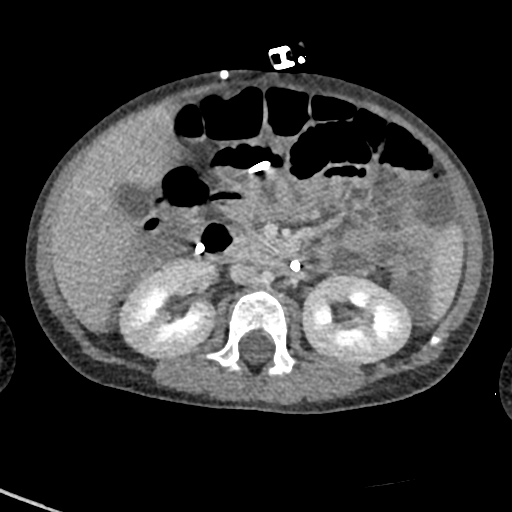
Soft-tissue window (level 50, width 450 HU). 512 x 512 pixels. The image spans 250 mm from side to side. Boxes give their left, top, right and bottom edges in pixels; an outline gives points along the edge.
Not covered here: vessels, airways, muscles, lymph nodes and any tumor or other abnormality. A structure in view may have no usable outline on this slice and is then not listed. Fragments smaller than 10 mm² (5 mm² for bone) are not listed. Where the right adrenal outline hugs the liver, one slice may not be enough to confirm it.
CT, axial slice, 3-year-old male, contrast given.
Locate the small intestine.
Outline (361, 107) (377, 111) (409, 128) (429, 148) (449, 180) (458, 201) (461, 220) (447, 223) (431, 245) (400, 231) (388, 232) (375, 236) (367, 247) (372, 265) (368, 274) (316, 272) (306, 251) (315, 242) (329, 242) (339, 237) (348, 223) (345, 212) (338, 211) (301, 224) (265, 221) (241, 226) (211, 209) (213, 179) (207, 163) (214, 148) (268, 139) (293, 140) (312, 124) (350, 121).
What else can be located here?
- Spinal canal: left=239, top=332, right=273, bottom=362
- Liver: outline (166, 104) (175, 106) (170, 128) (178, 148) (177, 158) (166, 168) (155, 187) (122, 178) (110, 188) (115, 210) (140, 229) (140, 236) (117, 286) (105, 326) (100, 332) (95, 332) (73, 312) (58, 284) (52, 257) (56, 210) (73, 172) (100, 139) (131, 118)
- Gallbladder: left=112, top=180, right=153, bottom=220
- Spleen: left=430, top=223, right=463, bottom=320
- Pancreas: left=244, top=232, right=282, bottom=263
- Duodenum: left=193, top=220, right=243, bottom=263; left=275, top=250, right=311, bottom=280
- Large intestine: outline (180, 162) (195, 165) (210, 187) (191, 253) (167, 261) (137, 283) (121, 303) (115, 329) (108, 332) (106, 327) (116, 297) (142, 238) (140, 224) (154, 210) (155, 191) (164, 175); outline (246, 84) (275, 84) (332, 94) (355, 103) (357, 110) (349, 119) (312, 122) (289, 139) (265, 137) (228, 143) (210, 140) (185, 143) (174, 135) (174, 116) (186, 101) (195, 100) (207, 92) (226, 94); outline (391, 234) (402, 234) (430, 249) (428, 272) (430, 321) (425, 325) (419, 326) (413, 322) (407, 306) (390, 287) (390, 273) (374, 263) (370, 257) (369, 251) (372, 242) (378, 237)
- Right kidney: outline (183, 259) (213, 265) (217, 278) (212, 283) (202, 282) (175, 291) (157, 312) (165, 323) (177, 321) (194, 302) (205, 301) (214, 311) (211, 330) (196, 347) (180, 355) (155, 357) (142, 353) (130, 345) (122, 334) (119, 321) (122, 307) (133, 290) (148, 276) (170, 262)
- Left kidney: outline (337, 275) (369, 280) (402, 303) (409, 315) (410, 329) (400, 347) (374, 361) (348, 361) (325, 355) (311, 345) (303, 326) (304, 304) (319, 282)
- Bones: outline (254, 292) (269, 294) (281, 306) (285, 319) (285, 346) (293, 361) (291, 368) (286, 372) (272, 373) (270, 371) (274, 365) (276, 347) (270, 334) (260, 326) (248, 330) (239, 339) (237, 367) (235, 369) (223, 365) (210, 356) (225, 347) (230, 333) (230, 321) (238, 301) (243, 296); left=432, top=337, right=438, bottom=343
- Skin surface: left=1, top=322, right=15, bottom=385; outline (262, 68) (291, 74) (312, 72) (361, 86) (396, 102) (428, 126) (455, 153) (477, 188) (493, 242) (493, 271) (487, 302) (475, 333) (457, 362) (436, 383) (410, 397) (331, 413) (220, 409) (155, 399) (109, 387) (82, 375) (56, 350) (38, 322) (26, 284) (26, 239) (38, 197) (60, 159) (97, 122) (143, 92) (196, 74); left=500, top=356, right=510, bottom=411